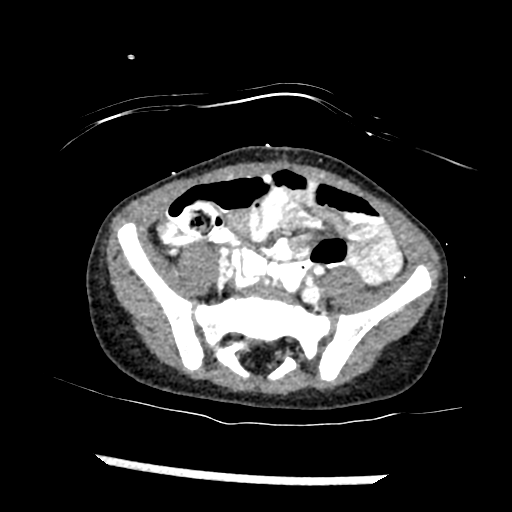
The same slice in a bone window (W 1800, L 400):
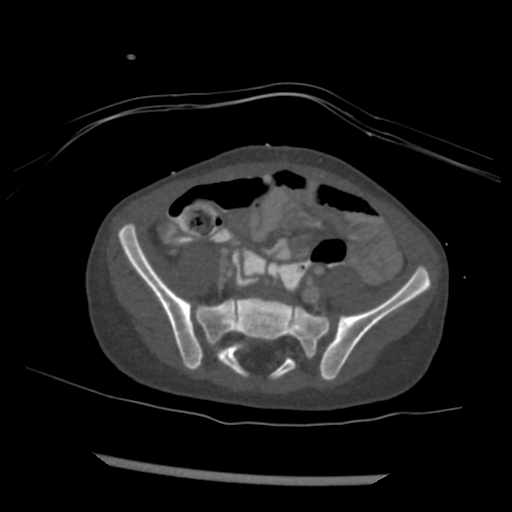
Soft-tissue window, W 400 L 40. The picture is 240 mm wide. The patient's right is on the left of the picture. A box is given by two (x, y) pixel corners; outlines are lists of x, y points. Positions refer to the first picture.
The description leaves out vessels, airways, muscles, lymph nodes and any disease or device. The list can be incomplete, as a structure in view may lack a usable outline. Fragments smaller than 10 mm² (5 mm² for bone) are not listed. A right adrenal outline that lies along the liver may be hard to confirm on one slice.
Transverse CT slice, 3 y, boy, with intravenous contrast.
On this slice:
- Large intestine: outline (262, 173) (271, 178) (269, 191) (247, 208) (229, 209) (224, 215) (227, 229) (240, 237) (247, 247) (273, 262) (289, 263) (305, 260) (311, 247) (327, 236) (343, 236) (348, 244) (345, 262) (333, 267) (313, 264) (295, 295) (267, 276) (253, 285) (238, 288) (234, 282) (231, 251) (224, 243) (196, 237) (197, 241) (182, 245) (175, 255) (164, 251) (158, 243) (154, 223) (166, 217) (165, 208) (183, 190) (199, 182)
- Small intestine: outline (275, 168) (296, 170) (313, 180) (370, 201) (386, 220) (403, 254) (401, 270) (386, 283) (371, 287) (348, 262) (350, 243) (340, 233) (317, 238) (307, 256) (298, 260) (275, 260) (247, 245) (228, 226) (226, 215) (233, 210) (248, 209) (267, 195) (273, 188) (271, 172)
- Bones: outline (127, 223) (135, 226) (138, 241) (159, 282) (172, 294) (190, 302) (193, 312) (199, 305) (211, 306) (235, 299) (301, 307) (317, 316) (323, 313) (330, 328) (317, 341) (315, 354) (308, 358) (299, 340) (288, 332) (261, 337) (236, 329) (223, 334) (211, 345) (193, 312) (194, 333) (203, 356) (198, 368) (188, 369) (162, 306) (124, 254) (117, 233); outline (234, 343) (242, 343) (244, 345) (243, 347) (235, 351) (234, 355) (240, 366) (248, 373) (246, 377) (236, 373) (229, 367) (224, 365) (216, 355) (219, 348) (225, 348); (269, 357)-(296, 379); outline (420, 265) (424, 266) (429, 273) (430, 287) (373, 325) (355, 345) (337, 375) (329, 381) (322, 379) (319, 369) (320, 361) (326, 347) (334, 338) (339, 317) (342, 314) (363, 312) (380, 304) (397, 291)
- Skin surface: outline (249, 146) (303, 148) (346, 163) (396, 199) (439, 243) (445, 257) (448, 280) (441, 335) (425, 371) (401, 393) (384, 400) (335, 410) (255, 408) (185, 397) (150, 387) (123, 372) (103, 350) (90, 318) (86, 274) (94, 240) (106, 217) (123, 200) (151, 184) (218, 155)